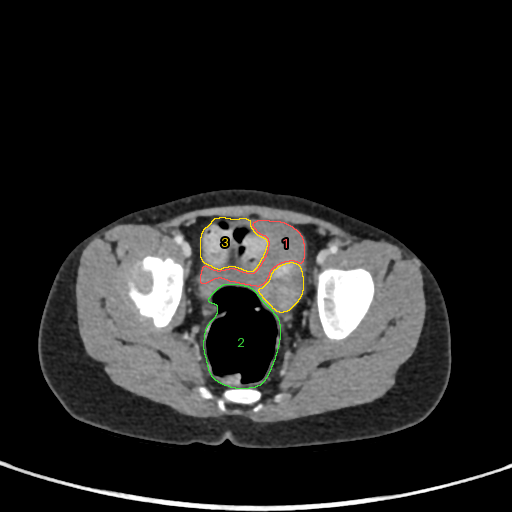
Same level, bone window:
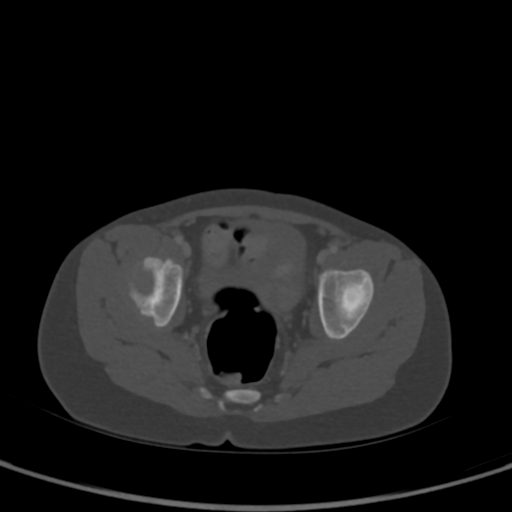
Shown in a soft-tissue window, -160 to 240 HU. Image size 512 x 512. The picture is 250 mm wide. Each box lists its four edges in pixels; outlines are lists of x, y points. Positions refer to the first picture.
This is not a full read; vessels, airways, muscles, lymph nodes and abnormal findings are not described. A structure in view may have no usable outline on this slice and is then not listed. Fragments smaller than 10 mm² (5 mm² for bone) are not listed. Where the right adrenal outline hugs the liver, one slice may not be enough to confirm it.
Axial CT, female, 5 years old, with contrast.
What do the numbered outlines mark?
1: urinary bladder
2: rectum
3: large intestine
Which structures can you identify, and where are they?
Large intestine at outline (219, 217) (246, 218) (250, 220) (253, 230) (266, 239) (267, 246) (263, 257) (253, 271) (246, 271) (234, 266) (217, 269) (202, 261) (200, 257) (201, 233) (214, 218); outline (289, 262) (296, 263) (300, 266) (303, 276) (303, 290) (298, 301) (289, 310) (279, 312) (272, 308) (259, 293) (258, 289) (269, 280) (274, 269). Urinary bladder at outline (257, 220) (280, 221) (296, 229) (302, 236) (304, 243) (303, 261) (299, 263) (290, 260) (278, 264) (270, 271) (266, 281) (259, 286) (229, 281) (220, 277) (201, 283) (200, 274) (202, 267) (205, 265) (218, 271) (234, 268) (247, 273) (253, 273) (259, 267) (266, 255) (269, 242) (264, 235) (257, 232) (253, 227) (253, 222). Gonad (ovary): left=201, top=304, right=216, bottom=315. Rectum at outline (223, 284) (252, 288) (279, 320) (280, 339) (275, 359) (265, 380) (255, 387) (224, 385) (215, 380) (208, 370) (203, 349) (204, 333) (217, 312) (217, 306) (208, 298). Bones at outline (148, 257) (161, 260) (170, 259) (182, 269) (179, 302) (169, 321) (160, 327) (150, 317) (141, 313) (131, 296) (133, 290) (145, 295) (152, 289) (154, 282) (152, 274) (143, 265) (144, 260); left=226, top=390, right=259, bottom=402; outline (327, 270) (364, 270) (369, 274) (373, 283) (373, 294) (364, 315) (347, 335) (339, 339) (326, 334) (318, 310) (319, 280) (321, 274). Skin surface at outline (226, 189) (260, 190) (318, 202) (390, 234) (423, 262) (443, 296) (451, 341) (447, 385) (427, 416) (400, 431) (369, 439) (255, 449) (201, 442) (169, 443) (132, 436) (77, 420) (68, 413) (49, 387) (38, 354) (42, 313) (52, 283) (66, 257) (91, 234) (130, 213) (185, 196).